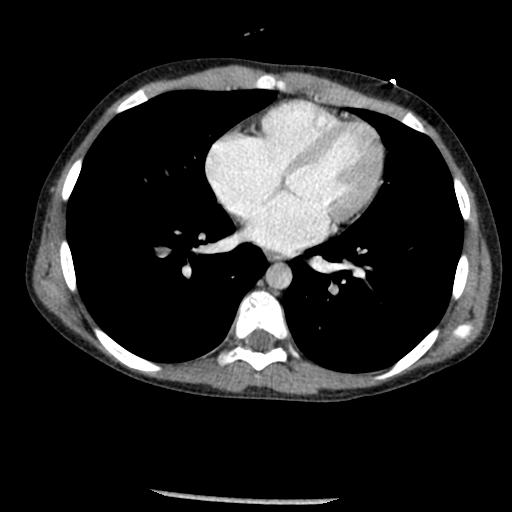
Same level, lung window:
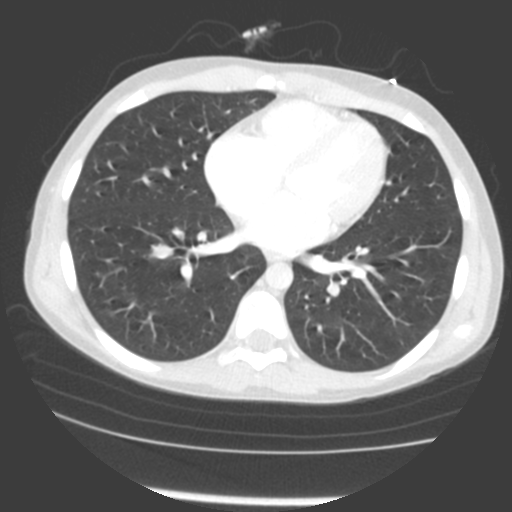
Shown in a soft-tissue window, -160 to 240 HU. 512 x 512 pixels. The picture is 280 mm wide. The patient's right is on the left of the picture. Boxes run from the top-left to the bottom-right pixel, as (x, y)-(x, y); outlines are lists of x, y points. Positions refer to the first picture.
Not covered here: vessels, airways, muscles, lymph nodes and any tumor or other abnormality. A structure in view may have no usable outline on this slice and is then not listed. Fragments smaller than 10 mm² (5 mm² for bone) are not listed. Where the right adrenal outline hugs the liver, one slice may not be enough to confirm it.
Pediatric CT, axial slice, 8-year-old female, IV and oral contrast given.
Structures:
- Right lung: outline (180, 90) (268, 90) (275, 94) (273, 100) (231, 126) (209, 146) (203, 161) (203, 173) (215, 203) (228, 216) (233, 230) (214, 241) (208, 241) (206, 233) (201, 231) (197, 235) (200, 242) (188, 250) (196, 256) (207, 256) (251, 244) (261, 251) (267, 266) (239, 301) (225, 336) (213, 348) (183, 361) (154, 361) (121, 345) (88, 310) (78, 288) (66, 234) (68, 202) (84, 159) (105, 127) (122, 112) (161, 94) with a hole (158, 244) (171, 247) (172, 253) (166, 258) (155, 257) (152, 246) with a hole (186, 258) (192, 266) (189, 280) (181, 274)
- Heart: outline (288, 97) (324, 103) (357, 116) (376, 130) (384, 151) (377, 189) (358, 215) (340, 232) (294, 254) (268, 249) (243, 236) (205, 172) (208, 153) (218, 139) (246, 118)
- Spinal canal: (250, 330)-(271, 351)
- Esophagus: (264, 250)-(285, 261)
- Left lung: outline (359, 110) (392, 118) (424, 134) (433, 143) (451, 177) (463, 223) (463, 237) (449, 300) (437, 323) (389, 365) (371, 371) (338, 371) (317, 363) (298, 346) (286, 319) (284, 294) (294, 278) (292, 261) (298, 259) (320, 274) (331, 276) (346, 270) (353, 278) (361, 280) (375, 296) (378, 295) (366, 276) (368, 272) (376, 272) (371, 265) (357, 263) (345, 256) (339, 261) (330, 261) (320, 253) (308, 252) (348, 229) (367, 210) (382, 186) (390, 183) (384, 176) (390, 150) (378, 130) (356, 112) with a hole (358, 245) (366, 247) (368, 252) (357, 256) (355, 248) with a hole (330, 277) (333, 281) (343, 277) (347, 280) (336, 296) (326, 289)
- Skeleton: (60, 243)-(75, 288); outline (78, 161) (80, 163) (80, 168) (77, 178) (68, 196) (64, 198) (62, 196) (64, 182) (72, 166); outline (97, 332) (103, 333) (128, 352) (158, 368) (153, 371) (146, 371) (126, 365) (108, 351) (100, 341); (118, 90)-(146, 111); outline (238, 347) (244, 350) (249, 350) (251, 352) (259, 352) (262, 354) (266, 354) (279, 348) (285, 353) (286, 356) (284, 360) (272, 361) (258, 370) (250, 363) (241, 358) (237, 358) (233, 361) (225, 363) (221, 361) (224, 356) (226, 356); (236, 292)-(286, 337); (258, 76)-(274, 87); outline (433, 331) (437, 332) (435, 339) (431, 345) (414, 362) (397, 373) (382, 378) (379, 377) (390, 372) (401, 359); (403, 113)-(423, 131); (453, 257)-(468, 297); outline (456, 180) (464, 188) (469, 200) (470, 209) (469, 215) (466, 218) (462, 214) (456, 196); (456, 325)-(469, 336)
- Outer skin contour: outline (210, 57) (323, 66) (365, 74) (412, 92) (442, 117) (465, 149) (481, 180) (501, 250) (501, 287) (495, 318) (488, 336) (472, 354) (409, 385) (344, 401) (211, 397) (158, 387) (125, 375) (72, 344) (48, 323) (29, 295) (25, 269) (36, 204) (56, 159) (95, 106) (122, 82) (161, 64)